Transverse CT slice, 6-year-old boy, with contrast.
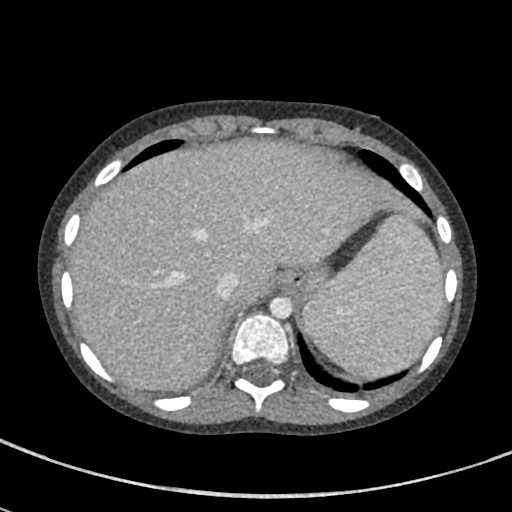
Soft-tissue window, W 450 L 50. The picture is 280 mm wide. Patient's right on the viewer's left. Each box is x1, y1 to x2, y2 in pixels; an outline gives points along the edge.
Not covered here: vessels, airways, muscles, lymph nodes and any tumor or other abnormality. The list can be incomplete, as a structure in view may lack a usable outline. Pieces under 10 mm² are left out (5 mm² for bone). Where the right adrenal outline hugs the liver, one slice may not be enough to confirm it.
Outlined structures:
| Label | Position |
|---|---|
| Spinal canal | x1=248 y1=359 x2=273 y2=385 |
| Right lung | outline [166, 141, 176, 141, 178, 143, 171, 149, 162, 151, 136, 163, 133, 163, 134, 159, 145, 150, 151, 146] |
| Left lung | outline [299, 336, 304, 340, 321, 363, 336, 375, 351, 382, 362, 385, 366, 382, 395, 374, 400, 374, 400, 376, 385, 385, 373, 389, 364, 389, 360, 387, 352, 392, 343, 392, 326, 387, 315, 381, 304, 369, 298, 347]; outline [361, 150, 370, 150, 375, 152, 392, 163, 401, 176, 422, 197, 429, 213, 428, 214, 423, 211, 401, 192, 366, 167, 359, 157, 359, 152] |
| Liver | outline [274, 137, 296, 138, 347, 154, 406, 196, 423, 212, 425, 222, 420, 223, 403, 212, 381, 211, 320, 260, 277, 267, 270, 293, 239, 307, 226, 317, 215, 363, 198, 384, 182, 390, 156, 391, 140, 389, 118, 379, 88, 342, 76, 310, 73, 248, 91, 205, 118, 177, 176, 148, 222, 139] |
| Spleen | outline [394, 214, 403, 214, 413, 220, 432, 244, 441, 266, 443, 298, 435, 329, 422, 355, 412, 364, 389, 375, 366, 379, 346, 370, 316, 346, 306, 331, 302, 312, 310, 297, 352, 260, 383, 220] |
| Stomach | x1=276 y1=263 x2=332 y2=293 |
| Skeleton | x1=62 y1=273 x2=71 y2=305; x1=64 y1=215 x2=79 y2=243; outline [82, 345, 85, 345, 89, 348, 99, 361, 108, 378, 101, 376, 89, 366, 82, 355]; x1=96 y1=161 x2=119 y2=184; x1=156 y1=397 x2=189 y2=410; x1=233 y1=316 x2=287 y2=362; outline [241, 379, 249, 382, 258, 388, 264, 388, 278, 380, 283, 385, 277, 391, 268, 394, 262, 400, 261, 405, 258, 408, 256, 406, 256, 401, 254, 397, 250, 393, 239, 388, 236, 384]; x1=330 y1=398 x2=367 y2=411; x1=400 y1=165 x2=421 y2=189; x1=421 y1=338 x2=441 y2=369; x1=438 y1=218 x2=450 y2=241; x1=446 y1=271 x2=456 y2=299 |
| Outer skin contour | outline [206, 100, 314, 102, 366, 112, 405, 135, 443, 177, 471, 235, 477, 274, 475, 303, 467, 334, 453, 363, 438, 384, 418, 403, 379, 423, 338, 433, 186, 435, 146, 425, 116, 411, 91, 393, 73, 373, 52, 335, 38, 287, 38, 249, 52, 204, 80, 164, 117, 129, 160, 108] |